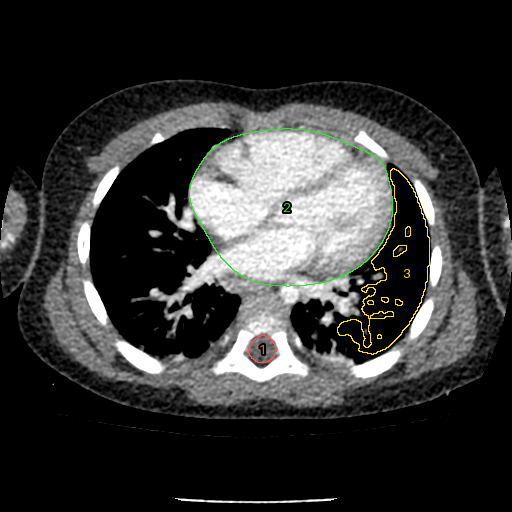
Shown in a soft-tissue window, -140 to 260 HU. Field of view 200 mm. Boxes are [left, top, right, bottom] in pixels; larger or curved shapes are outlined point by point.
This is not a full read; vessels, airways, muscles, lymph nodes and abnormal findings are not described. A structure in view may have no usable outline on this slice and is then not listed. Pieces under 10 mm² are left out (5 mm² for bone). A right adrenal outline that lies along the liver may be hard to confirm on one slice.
Axial CT image, girl, younger than 2 years, with intravenous contrast.
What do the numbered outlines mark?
1: spinal canal
2: heart
3: left lung
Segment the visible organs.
- Right lung: outline 197,128 216,128 228,133 208,149 193,170 180,213 176,212 176,199 172,193 167,202 158,207 174,227 172,234 176,238 181,240 184,232 194,234 200,230 207,238 209,251 201,263 185,266 183,277 170,291 155,286 144,298 165,304 162,319 169,323 166,330 169,339 175,336 182,319 188,321 194,317 194,295 203,286 212,286 236,296 239,304 224,330 215,339 209,339 202,351 193,355 182,350 153,352 129,341 106,309 94,283 90,264 92,226 114,181 131,162 180,132
- Heart: outline 282,128 310,130 337,138 372,154 386,170 392,196 388,230 365,262 340,277 289,286 251,281 220,257 192,209 190,183 212,148 233,136
- Esophagus: [231, 279, 271, 292]
- Spinal canal: [248, 335, 276, 362]
- Left lung: outline 392,168 407,179 417,197 429,237 429,265 421,302 409,324 388,347 371,354 359,351 359,345 349,335 339,335 337,327 343,321 356,319 361,322 365,338 363,344 367,347 371,343 369,319 361,308 363,299 375,290 369,287 364,292 361,288 386,278 384,269 375,270 371,260 394,225 396,202 390,179
- Bones: [77, 223, 89, 263]; [84, 281, 106, 324]; [93, 167, 118, 205]; outline 119,341 125,342 153,358 160,364 162,369 158,373 150,373 135,366 118,349 116,343; [152, 133, 163, 143]; outline 262,315 266,318 272,317 275,322 270,326 270,330 255,334 248,341 243,354 256,367 264,368 280,354 271,335 281,330 286,335 287,344 292,354 306,367 306,374 281,373 269,379 258,381 236,371 216,373 214,368 230,352 239,332 241,330 250,331 248,325 251,322 258,322; outline 396,350 399,351 400,354 396,361 386,370 374,376 365,378 357,377 352,372 352,367 361,365 388,352; [355, 131, 386, 157]; [410, 299, 433, 338]; [415, 180, 434, 224]; [430, 246, 442, 285]
- Skin surface: outline 171,79 207,80 258,88 317,81 363,82 405,94 439,116 510,203 510,207 506,207 511,239 507,298 510,308 491,353 477,376 441,397 378,414 325,420 213,420 153,413 116,403 85,389 45,363 24,339 13,302 1,290 0,229 4,212 1,203 19,178 40,167 64,129 89,106 124,88